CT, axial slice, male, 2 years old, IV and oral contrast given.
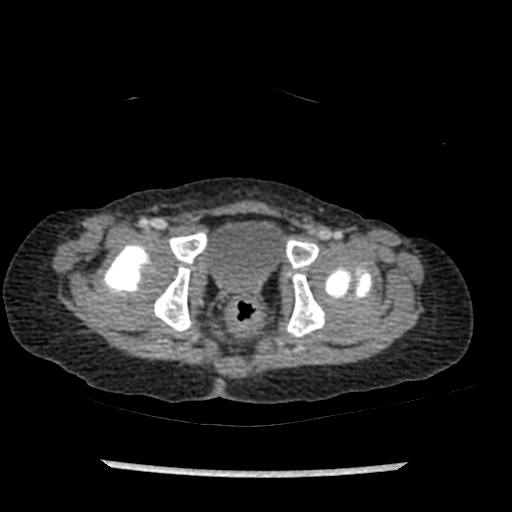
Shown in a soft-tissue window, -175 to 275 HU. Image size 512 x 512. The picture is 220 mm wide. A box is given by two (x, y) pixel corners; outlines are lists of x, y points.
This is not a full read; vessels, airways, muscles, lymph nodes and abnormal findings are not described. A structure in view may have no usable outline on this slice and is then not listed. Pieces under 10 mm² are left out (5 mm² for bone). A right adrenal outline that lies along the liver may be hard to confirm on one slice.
Anatomy:
| Structure | Location |
|---|---|
| Urinary bladder | outline (236, 221) (270, 224) (282, 237) (277, 262) (262, 285) (246, 293) (230, 293) (223, 290) (218, 285) (210, 264) (210, 238) (226, 224) |
| Rectum | (224, 295)-(266, 339) |
| Right femoral head | (104, 244)-(151, 292) |
| Left femoral head | (325, 268)-(350, 299); (354, 266)-(371, 299) |
| Other bones | (154, 267)-(190, 330); (170, 233)-(206, 263); (286, 240)-(318, 268); outline (295, 274) (301, 274) (305, 277) (314, 301) (324, 313) (324, 321) (321, 327) (313, 329) (300, 336) (295, 335) (287, 329) (294, 312) (296, 301) (293, 280) |
| Skin surface | outline (216, 177) (249, 177) (287, 184) (441, 248) (459, 269) (471, 299) (472, 331) (463, 354) (446, 369) (424, 379) (320, 401) (253, 404) (210, 399) (169, 402) (92, 387) (31, 353) (18, 341) (1, 303) (1, 275) (23, 239) (41, 220) (55, 212) (99, 206) (143, 190) |